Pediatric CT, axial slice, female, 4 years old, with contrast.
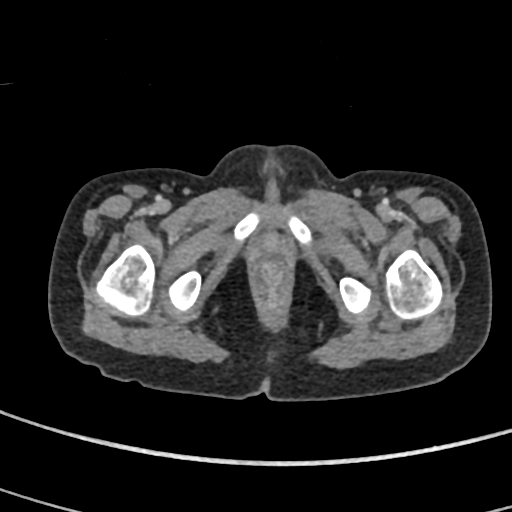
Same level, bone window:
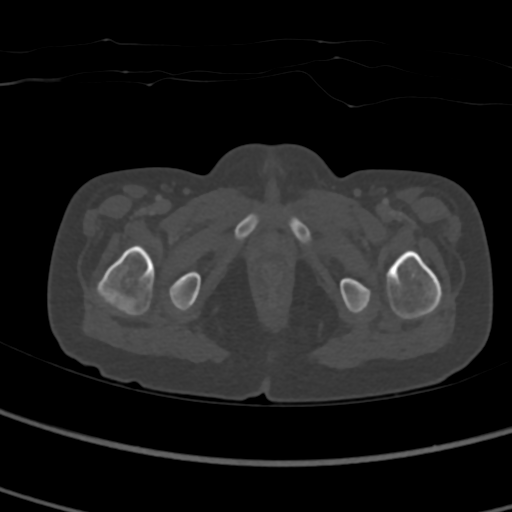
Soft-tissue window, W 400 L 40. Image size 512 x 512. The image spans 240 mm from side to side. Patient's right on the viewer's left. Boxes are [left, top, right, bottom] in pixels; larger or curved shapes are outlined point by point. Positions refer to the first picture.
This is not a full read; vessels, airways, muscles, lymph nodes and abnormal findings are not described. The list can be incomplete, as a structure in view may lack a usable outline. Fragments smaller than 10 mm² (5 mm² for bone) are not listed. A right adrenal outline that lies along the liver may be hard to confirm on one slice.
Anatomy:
Right proximal femur: outline 133,246 141,246 147,252 153,265 151,304 140,315 129,315 116,309 96,289 107,269 126,249; 6.3 cm²
Left proximal femur: outline 407,251 414,251 419,255 441,286 441,296 437,306 428,313 414,318 398,316 393,310 387,295 386,274 394,261; 6.2 cm²
Other bones: [169, 271, 200, 310]; [234, 214, 257, 239]; [289, 217, 310, 242]; [340, 278, 370, 312]
Skin surface: outline 255,144 304,148 333,170 344,174 366,170 421,172 449,180 462,189 474,204 483,226 492,279 489,331 474,357 436,383 400,393 334,401 280,402 257,397 223,399 159,391 112,379 70,356 58,342 50,323 48,278 56,237 75,194 91,180 123,170 171,168 201,172 232,150